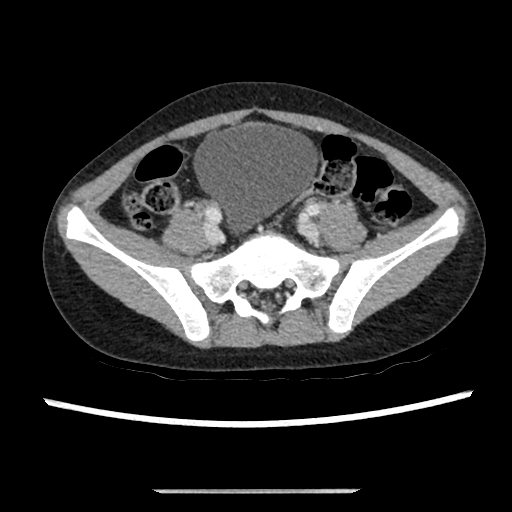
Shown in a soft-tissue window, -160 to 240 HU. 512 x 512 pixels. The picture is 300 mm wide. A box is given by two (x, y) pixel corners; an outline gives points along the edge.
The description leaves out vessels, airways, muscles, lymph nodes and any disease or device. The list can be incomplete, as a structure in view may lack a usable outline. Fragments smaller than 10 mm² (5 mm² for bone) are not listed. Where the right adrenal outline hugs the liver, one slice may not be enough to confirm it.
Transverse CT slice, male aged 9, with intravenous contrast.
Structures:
Large intestine: outline (167, 141) (179, 147) (185, 155) (180, 170) (172, 179) (179, 189) (180, 202) (172, 212) (165, 215) (158, 215) (146, 208) (154, 227) (148, 232) (141, 232) (130, 225) (122, 206) (121, 194) (126, 189) (142, 194) (146, 184) (133, 180) (133, 169) (147, 151); outline (326, 133) (347, 134) (354, 139) (361, 154) (379, 156) (389, 164) (396, 180) (414, 198) (413, 209) (404, 221) (393, 227) (372, 221) (365, 206) (349, 193) (335, 197) (312, 194) (292, 205) (310, 187) (320, 169) (320, 140); 31.7 cm²
Urinary bladder: outline (249, 121) (266, 122) (301, 132) (312, 142) (317, 164) (310, 183) (303, 191) (233, 237) (221, 204) (200, 185) (193, 160) (198, 146) (209, 135); 32.9 cm²
Bones: outline (74, 207) (82, 212) (107, 241) (128, 256) (148, 265) (178, 270) (206, 314) (208, 334) (200, 340) (190, 339) (171, 306) (133, 268) (100, 247) (69, 238) (66, 235) (67, 215); outline (262, 236) (282, 238) (309, 254) (334, 259) (339, 264) (338, 271) (322, 294) (304, 297) (299, 306) (292, 310) (282, 311) (298, 286) (291, 278) (286, 277) (273, 287) (258, 287) (248, 279) (239, 281) (235, 293) (246, 300) (252, 309) (264, 314) (268, 319) (266, 322) (254, 315) (241, 316) (230, 299) (213, 301) (191, 275) (195, 264) (223, 258) (246, 242); outline (450, 208) (458, 218) (457, 233) (417, 249) (390, 268) (372, 284) (361, 299) (353, 315) (350, 328) (344, 332) (334, 331) (328, 324) (330, 306) (352, 264) (358, 260) (387, 255) (403, 247) (429, 229)
Skin surface: outline (236, 81) (289, 83) (333, 96) (423, 147) (460, 179) (481, 218) (485, 256) (473, 293) (441, 331) (407, 351) (359, 365) (300, 371) (194, 373) (113, 359) (89, 346) (67, 324) (52, 300) (42, 262) (46, 226) (64, 187) (91, 160) (162, 107) (202, 88)